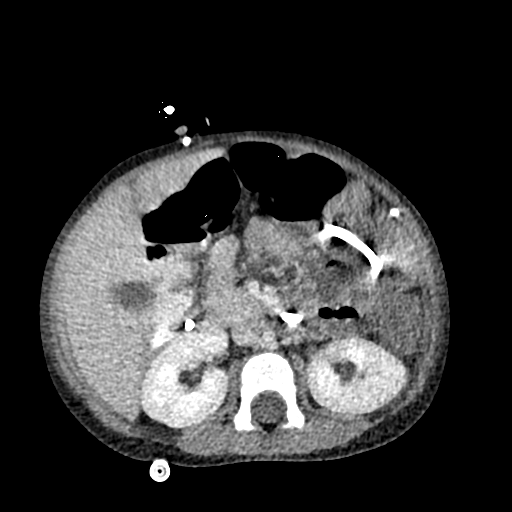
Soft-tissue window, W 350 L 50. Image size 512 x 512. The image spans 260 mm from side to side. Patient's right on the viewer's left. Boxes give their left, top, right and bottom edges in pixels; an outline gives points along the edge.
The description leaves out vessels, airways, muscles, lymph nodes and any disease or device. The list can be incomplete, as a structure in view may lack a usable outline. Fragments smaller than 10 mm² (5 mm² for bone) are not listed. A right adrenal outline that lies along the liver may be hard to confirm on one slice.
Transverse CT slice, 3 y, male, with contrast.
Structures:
| Organ or tissue | Where |
|---|---|
| Spinal canal | left=250, top=390, right=287, bottom=423 |
| Liver | outline (210, 148) (219, 148) (221, 152) (199, 165) (179, 187) (138, 213) (143, 270) (113, 282) (106, 290) (107, 299) (115, 307) (130, 313) (149, 313) (151, 320) (138, 413) (134, 420) (126, 419) (91, 389) (68, 341) (62, 311) (62, 282) (68, 255) (86, 220) (119, 188) (164, 162) |
| Gallbladder | left=107, top=276, right=159, bottom=312 |
| Pancreas | left=203, top=288, right=266, bottom=326 |
| Duodenum | outline (198, 303) (200, 303) (204, 307) (211, 320) (211, 324) (196, 327) (183, 332) (178, 332) (175, 329) (175, 327); left=264, top=302, right=297, bottom=337 |
| Small intestine | outline (352, 177) (381, 194) (401, 212) (421, 258) (422, 288) (383, 293) (369, 309) (359, 335) (294, 343) (286, 343) (286, 338) (296, 327) (298, 309) (288, 295) (302, 279) (303, 271) (298, 265) (277, 263) (232, 287) (214, 291) (203, 298) (200, 296) (196, 278) (202, 260) (215, 240) (228, 232) (243, 236) (248, 221) (255, 214) (284, 225) (315, 224) (325, 216) (328, 204) (348, 188) |
| Large intestine | outline (242, 140) (284, 142) (323, 154) (344, 168) (348, 184) (328, 202) (321, 218) (307, 224) (270, 219) (255, 207) (254, 197) (245, 192) (235, 224) (215, 237) (203, 253) (194, 281) (197, 301) (174, 326) (177, 335) (150, 361) (151, 311) (159, 304) (161, 295) (143, 274) (146, 260) (139, 214) (183, 186) (202, 164) (223, 155) (231, 143); outline (413, 290) (421, 290) (422, 293) (422, 319) (417, 358) (410, 365) (381, 343) (362, 336) (362, 327) (371, 309) (383, 295) (390, 292) |
| Right kidney | outline (208, 326) (219, 327) (227, 333) (226, 349) (213, 360) (190, 365) (181, 373) (180, 379) (186, 385) (195, 387) (208, 369) (216, 367) (223, 370) (227, 374) (228, 384) (221, 403) (208, 418) (188, 427) (171, 427) (149, 417) (140, 407) (140, 391) (148, 366) (176, 337) |
| Left kidney | outline (349, 337) (364, 338) (388, 349) (404, 363) (408, 371) (407, 381) (401, 391) (388, 403) (372, 411) (348, 413) (327, 408) (319, 404) (309, 390) (307, 365) (311, 357) (332, 340) |
| Bones | outline (265, 353) (277, 354) (286, 360) (292, 372) (295, 403) (303, 416) (303, 424) (299, 428) (284, 426) (288, 423) (287, 404) (280, 393) (274, 389) (259, 391) (252, 398) (249, 406) (252, 429) (238, 430) (235, 426) (234, 418) (240, 409) (242, 401) (241, 388) (244, 366) (254, 356) |
| Skin surface | outline (181, 130) (281, 130) (317, 138) (371, 165) (392, 182) (420, 213) (435, 239) (445, 270) (450, 337) (443, 376) (433, 400) (422, 416) (400, 436) (379, 447) (337, 459) (181, 467) (159, 476) (141, 462) (100, 442) (63, 404) (46, 368) (38, 322) (40, 284) (52, 244) (72, 211) (103, 175) (126, 158) (160, 144) |